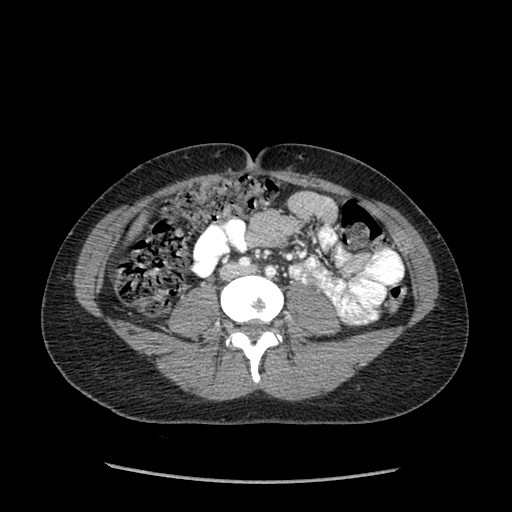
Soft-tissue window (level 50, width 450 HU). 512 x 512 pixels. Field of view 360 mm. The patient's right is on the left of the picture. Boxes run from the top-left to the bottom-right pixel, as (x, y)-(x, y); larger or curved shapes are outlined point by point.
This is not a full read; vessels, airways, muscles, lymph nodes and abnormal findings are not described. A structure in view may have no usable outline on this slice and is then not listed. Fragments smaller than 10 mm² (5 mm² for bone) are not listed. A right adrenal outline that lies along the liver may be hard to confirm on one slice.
Axial CT, girl aged 16, with intravenous and oral contrast.
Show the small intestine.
Outline (302, 190) (322, 194) (335, 202) (337, 210) (332, 225) (343, 248) (356, 254) (381, 247) (394, 251) (401, 258) (403, 277) (387, 286) (380, 314) (375, 320) (359, 325) (343, 323) (321, 289) (290, 277) (290, 265) (312, 255) (332, 272) (336, 269) (331, 255) (325, 254) (320, 247) (317, 229) (323, 224) (317, 218) (296, 231) (285, 246) (257, 247) (243, 253) (229, 251) (220, 257) (213, 271) (204, 278) (190, 270) (196, 243) (209, 226) (230, 217) (247, 223) (269, 209) (288, 214) (288, 199).
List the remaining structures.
- Large intestine: outline (242, 174) (275, 178) (286, 185) (285, 189) (274, 203) (251, 216) (225, 215) (194, 235) (189, 243) (186, 289) (164, 316) (144, 317) (123, 304) (113, 285) (118, 259) (141, 234) (159, 205) (182, 190); (335, 198)-(391, 251); (388, 282)-(406, 312)
- Bones: (220, 276)-(283, 322); outline (235, 332) (243, 333) (252, 345) (257, 343) (264, 332) (272, 332) (277, 337) (278, 336) (280, 338) (274, 345) (268, 347) (262, 354) (257, 367) (259, 380) (256, 382) (252, 378) (250, 362) (248, 358) (243, 350) (235, 346) (231, 341) (231, 336)
- Skin surface: outline (213, 142) (233, 144) (253, 153) (275, 144) (307, 144) (340, 152) (380, 172) (419, 207) (441, 235) (457, 266) (469, 324) (461, 361) (436, 395) (411, 411) (369, 423) (149, 423) (123, 417) (107, 409) (65, 379) (48, 353) (40, 319) (48, 275) (63, 241) (87, 209) (136, 166) (172, 150)